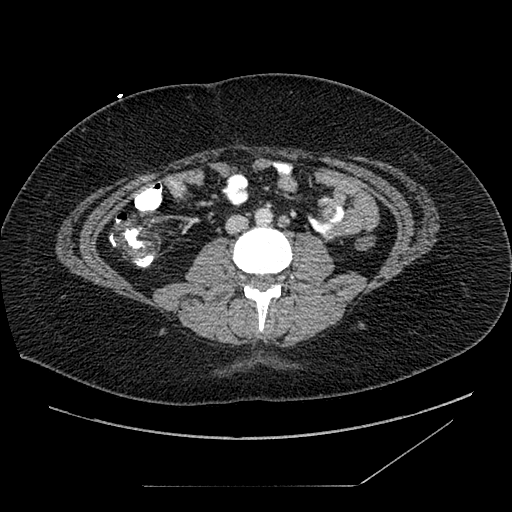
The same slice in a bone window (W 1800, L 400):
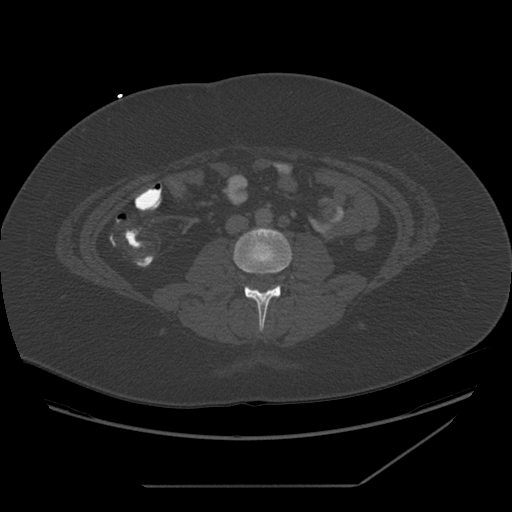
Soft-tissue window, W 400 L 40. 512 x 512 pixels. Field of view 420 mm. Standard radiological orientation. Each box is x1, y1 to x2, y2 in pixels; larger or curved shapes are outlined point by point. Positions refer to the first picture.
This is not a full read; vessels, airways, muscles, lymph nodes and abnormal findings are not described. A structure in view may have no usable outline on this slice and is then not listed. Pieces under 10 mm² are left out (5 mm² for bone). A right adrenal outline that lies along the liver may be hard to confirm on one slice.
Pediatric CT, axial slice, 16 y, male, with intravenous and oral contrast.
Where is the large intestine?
Outline [121, 210, 136, 212, 148, 218, 159, 227, 161, 233, 161, 248, 147, 267, 135, 265, 126, 253, 115, 248, 109, 242, 115, 216]; outline [366, 233, 376, 234, 377, 243, 371, 249, 359, 251, 354, 247, 354, 242, 360, 236]; about 16.9 cm² on this slice.
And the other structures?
Small intestine: outline [183, 169, 198, 169, 203, 174, 202, 180, 187, 187, 186, 189, 189, 196, 186, 199, 176, 200, 170, 195, 167, 195, 152, 210, 143, 211, 137, 208, 134, 203, 136, 197, 150, 183, 164, 174]; outline [213, 160, 225, 162, 247, 177, 247, 191, 249, 197, 243, 204, 235, 205, 227, 199, 225, 196, 225, 180, 220, 175, 215, 173, 210, 167, 210, 162]; outline [259, 159, 278, 159, 292, 162, 294, 164, 292, 174, 297, 185, 296, 191, 289, 194, 278, 187, 277, 175, 273, 166, 271, 166, 262, 173, 259, 173, 254, 168, 254, 163]; outline [321, 167, 353, 176, 369, 189, 377, 202, 378, 222, 375, 226, 347, 239, 328, 241, 310, 225, 308, 216, 313, 213, 322, 219, 334, 191, 332, 185, 317, 182, 317, 171]; about 45.7 cm² on this slice
Skeleton: outline [260, 227, 278, 231, 283, 235, 289, 245, 291, 259, 288, 264, 279, 271, 273, 273, 251, 273, 240, 268, 234, 261, 234, 247, 237, 241, 247, 232]; outline [247, 286, 260, 292, 265, 292, 274, 286, 279, 287, 279, 295, 273, 297, 269, 301, 265, 315, 265, 320, 263, 323, 263, 327, 261, 329, 258, 322, 258, 309, 256, 302, 253, 299, 246, 296, 244, 292, 244, 288]
Outer skin contour: outline [273, 72, 315, 76, 367, 92, 424, 126, 470, 168, 491, 197, 511, 244, 510, 292, 491, 330, 458, 357, 399, 383, 346, 397, 296, 403, 244, 401, 207, 407, 139, 403, 92, 389, 27, 361, 14, 338, 1, 290, 1, 225, 20, 189, 44, 155, 80, 121, 122, 96, 161, 86, 201, 84]